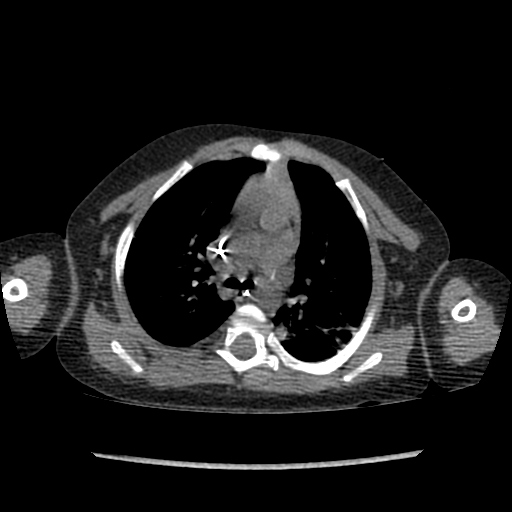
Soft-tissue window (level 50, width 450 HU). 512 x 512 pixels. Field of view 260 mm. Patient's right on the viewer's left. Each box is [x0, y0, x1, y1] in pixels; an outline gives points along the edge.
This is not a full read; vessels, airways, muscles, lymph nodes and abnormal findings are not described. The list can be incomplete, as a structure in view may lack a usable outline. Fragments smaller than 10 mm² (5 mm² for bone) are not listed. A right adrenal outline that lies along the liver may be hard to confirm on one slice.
Axial CT, female aged 2.
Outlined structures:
Spinal canal at [231, 331, 255, 357]. Right lung at outline 237,158 249,160 249,173 235,195 217,236 206,245 204,252 196,254 201,265 193,268 195,272 204,266 210,268 203,281 215,287 221,300 231,302 233,310 215,329 193,343 164,343 144,328 128,297 124,274 130,245 152,205 177,182 203,164. Left lung: outline 291,160 319,166 331,176 361,223 371,260 371,292 361,321 351,328 350,338 334,354 318,361 304,361 289,353 282,344 284,333 272,322 283,304 292,304 299,298 289,295 301,228 300,205 288,172. Esophagus: [235, 289, 255, 302]. Skeleton at [2, 278, 27, 301]; outline 114,341 117,342 124,351 124,353 141,368 140,371 136,371 130,363 113,350 112,342; outline 128,227 130,227 132,235 125,254 123,266 120,270 118,280 116,276 115,266 116,250 122,234; outline 185,162 188,163 191,167 182,175 178,175 176,179 155,198 154,195 156,192 174,175; outline 236,320 253,326 253,328 263,336 263,346 265,348 266,355 272,355 277,358 277,369 274,369 267,363 260,363 247,369 238,371 217,352 217,350 226,349 236,359 240,361 248,360 256,354 257,350 255,340 248,331 243,331 238,334 229,345 226,345 225,341 228,334 228,329 233,328 235,326; [238, 305, 264, 321]; [252, 144, 279, 161]; outline 370,314 371,320 369,327 359,345 344,362 329,373 315,374 287,365 282,360 274,347 267,340 268,336 271,333 281,347 297,361 310,364 324,362 335,356 352,340; outline 344,179 348,181 351,189 363,210 366,224 358,215 352,196 348,189 346,187 342,188 336,183; outline 378,352 381,354 381,358 377,363 371,367 368,367 358,372 348,381 346,381 343,378 344,376 352,374 373,354; [451, 299, 476, 321]. Outer skin contour at outline 203,124 236,124 328,136 362,148 387,164 432,210 458,255 484,262 510,280 510,299 499,333 478,378 465,387 433,388 405,401 339,410 298,413 185,411 116,401 74,378 51,351 30,353 22,350 1,303 1,240 58,230 86,195 130,155 165,134.